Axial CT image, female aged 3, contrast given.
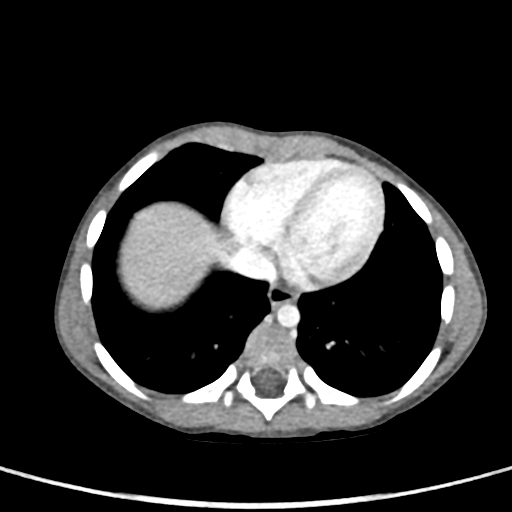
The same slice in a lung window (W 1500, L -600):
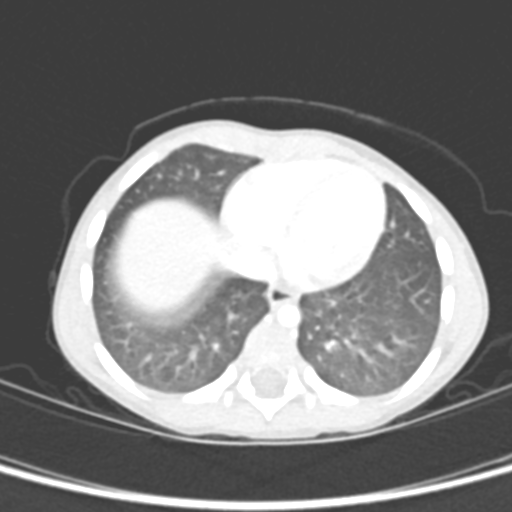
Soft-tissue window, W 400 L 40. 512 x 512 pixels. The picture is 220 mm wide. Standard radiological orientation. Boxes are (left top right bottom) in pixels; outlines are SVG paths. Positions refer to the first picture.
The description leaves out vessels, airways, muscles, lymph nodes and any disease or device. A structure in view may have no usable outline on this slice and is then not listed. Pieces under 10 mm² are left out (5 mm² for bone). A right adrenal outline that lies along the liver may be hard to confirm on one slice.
On this slice:
[{"structure": "spinal canal", "location": ["outline M262 365L276 366L283 372V388L281 392L275 396H265L259 394L252 384L250 378L251 371L255 367Z"]},
{"structure": "right lung", "location": ["outline M189 144L249 156L258 162L242 171L227 186L215 214L184 197H159L140 205L127 216L110 250L106 266L108 275L104 282L110 285L111 301L118 302L129 315L121 325L127 330L141 325L158 329L179 326L230 276L263 282L266 285L263 296L269 309L248 331L237 356L216 378L189 391H166L137 381L106 348L94 314L92 267L94 251L108 215L122 195L155 164Z with a hole M192 345L199 348L198 356L195 362L187 363Z"]},
{"structure": "left lung", "location": ["outline M385 184L392 186L407 201L425 225L433 243L441 273L439 321L427 354L400 385L383 393L356 395L327 383L302 356L298 349V328L303 317L300 299L304 294L324 292L343 284L368 263L386 230Z with a hole M344 337L362 347L375 362L369 364L360 355L353 354L342 341Z with a hole M328 339H336L340 347L334 352H327L323 343Z with a hole M378 342L394 355L390 358L378 351L374 347Z"]},
{"structure": "heart", "location": ["outline M312 157L353 162L371 172L381 184L384 198L382 225L363 265L335 284L303 292L220 265V213L236 182L265 162Z"]},
{"structure": "esophagus", "location": ["(267 283 298 308)"]},
{"structure": "liver", "location": ["outline M164 201L185 204L213 222L219 230V250L216 263L184 300L171 309L149 312L139 307L125 291L118 277L117 261L124 233L134 214L146 206Z"]},
{"structure": "bones", "location": ["(80 267 91 297)", "(88 213 104 244)", "outline M98 346L104 348L119 368L130 379L137 390L136 393L125 388L116 381L108 372L97 354L96 349Z", "(121 154 155 186)", "outline M231 368L238 378L242 376L249 378L254 393L260 398L280 397L284 392L291 372L301 378L305 371L310 369L324 383L350 396L353 402L349 405L326 403L309 384L305 383L301 392L289 399L272 415L266 416L239 391L235 381L229 384L212 401L194 403L187 400L186 398L190 393L212 383Z", "outline M433 351H437L438 357L429 374L416 388L409 393L402 395L401 392L405 384Z", "(402 188 429 219)", "(436 240 453 272)", "(442 288 453 318)"]},
{"structure": "skin surface", "location": ["outline M208 122H229L268 131L311 130L341 136L388 160L449 215L463 235L479 269L486 309L483 328L475 346L438 389L388 421L367 429L287 439H260L202 435L171 429L117 401L74 366L56 333L54 304L62 267L80 221L100 191L137 154L169 134Z"]}]